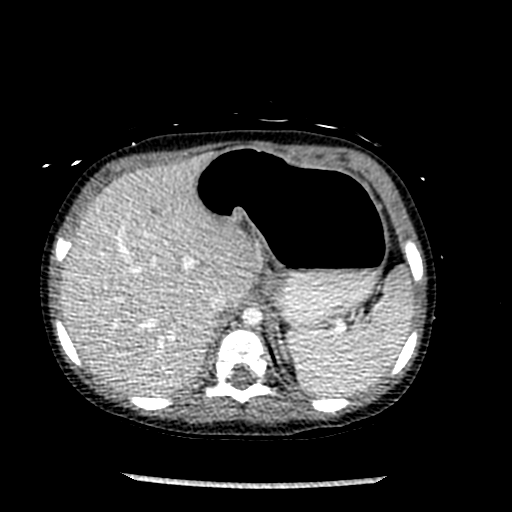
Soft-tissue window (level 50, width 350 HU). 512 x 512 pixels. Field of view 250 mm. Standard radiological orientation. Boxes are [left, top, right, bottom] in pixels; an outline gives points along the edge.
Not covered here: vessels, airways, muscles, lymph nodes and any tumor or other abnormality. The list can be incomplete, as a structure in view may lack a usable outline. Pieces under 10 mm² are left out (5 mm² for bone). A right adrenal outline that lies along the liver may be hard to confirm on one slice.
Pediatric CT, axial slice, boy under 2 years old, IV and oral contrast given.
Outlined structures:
- Liver: outline 209,151 211,154 194,175 193,194 206,214 236,225 250,238 255,258 251,284 244,297 217,318 200,370 190,386 163,397 118,391 85,364 66,328 60,287 68,251 89,204 110,182 133,170 172,164
- Stomach: outline 241,144 258,146 302,162 341,168 357,176 372,191 387,222 390,247 375,291 359,308 336,319 299,323 286,321 276,304 274,291 277,279 273,264 249,223 245,218 236,222 225,221 201,206 194,188 200,169 215,153
- Spinal canal: outline 238,363 248,364 255,374 255,380 253,384 244,389 238,389 232,386 228,380 228,374 231,368
- Pancreas: [261, 268, 275, 296]
- Left adrenal gland: outline 272,314 278,319 280,335 293,370 292,372 286,366 279,352 273,325
- Spleen: outline 401,263 406,265 411,275 414,307 405,341 386,375 369,389 343,396 321,396 304,391 285,332 300,327 346,329 359,325 378,304 386,276
- Skeleton: [56, 238, 70, 260]; [56, 322, 80, 364]; [132, 396, 170, 409]; outline 237,330 249,331 259,339 263,351 259,357 266,363 265,369 260,376 248,364 244,362 235,363 230,369 231,373 228,374 228,377 224,378 224,381 239,390 244,390 259,381 261,385 267,387 271,392 251,396 242,402 230,395 209,396 206,394 207,389 214,388 219,383 216,363 219,358 218,353 222,342 226,336; [313, 398, 348, 412]; [392, 332, 416, 373]; outline 409,242 415,246 421,259 422,274 420,278 417,280 414,278 405,251 405,247
- Outer skin contour: outline 263,127 315,130 353,140 385,159 407,185 425,227 436,282 429,342 413,381 393,404 372,417 340,427 274,437 179,435 122,419 96,407 75,389 61,370 50,347 42,317 42,254 52,222 65,197 90,164 135,140 165,132